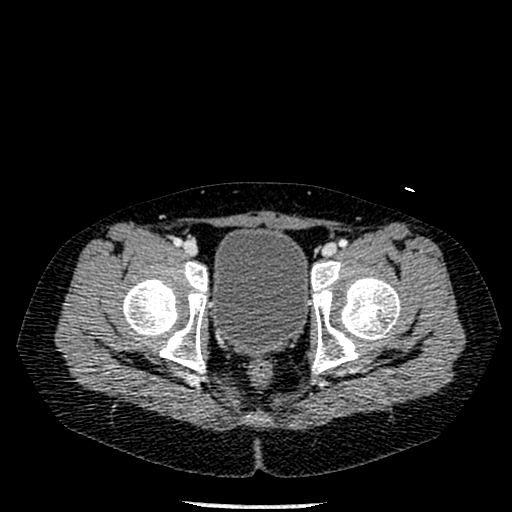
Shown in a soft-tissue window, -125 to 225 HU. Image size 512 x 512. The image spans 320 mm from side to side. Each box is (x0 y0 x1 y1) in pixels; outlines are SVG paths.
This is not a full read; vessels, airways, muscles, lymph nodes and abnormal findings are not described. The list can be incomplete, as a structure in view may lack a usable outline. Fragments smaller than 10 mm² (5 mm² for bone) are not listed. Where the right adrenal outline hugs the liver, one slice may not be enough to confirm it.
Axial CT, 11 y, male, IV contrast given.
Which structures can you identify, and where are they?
The upper right femur is at (124 280 175 334). Bladder: outline M249 229L269 230L289 237L300 247L306 264L307 310L301 329L286 347L263 355L233 348L217 325L213 307L215 261L220 243L232 232Z. Rectum: (247 358 272 391). Upper left femur at outline M361 279H375L386 283L394 290L399 301V310L395 322L384 335L376 339H366L354 335L344 325L341 318L349 289Z. Remaining bones at (123 288 130 296); outline M188 262L202 266L205 269L207 277L205 290L207 302L203 309L199 329V345L204 366L203 371L193 369L160 355V351L167 345L170 338L176 332L184 329L190 320L188 296L199 290L186 277L185 271Z; outline M331 261L339 263V270L337 278L325 288L331 293L328 323L352 342L354 351L358 355L354 359L344 361L314 375L311 372V364L315 359L318 347V324L312 301L314 294L322 290H314L311 283L312 269L316 264Z. Body surface (skin): outline M225 182H292L344 192L430 224L451 236L467 252L489 290L497 311L499 330L477 383L437 435L405 451L336 473L313 477H276L264 473L246 477H211L144 461L80 435L60 420L34 383L18 347L24 314L54 254L76 233L122 208L180 190Z.